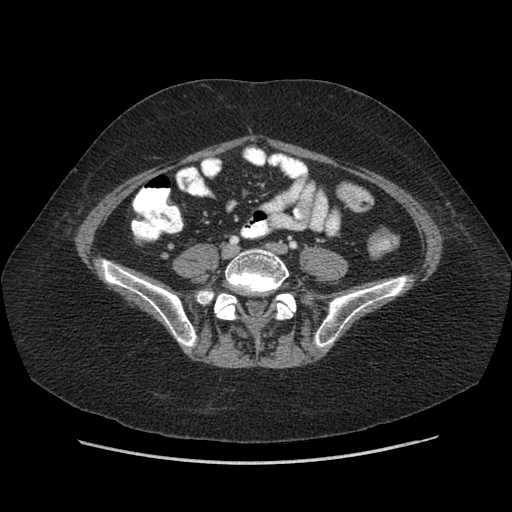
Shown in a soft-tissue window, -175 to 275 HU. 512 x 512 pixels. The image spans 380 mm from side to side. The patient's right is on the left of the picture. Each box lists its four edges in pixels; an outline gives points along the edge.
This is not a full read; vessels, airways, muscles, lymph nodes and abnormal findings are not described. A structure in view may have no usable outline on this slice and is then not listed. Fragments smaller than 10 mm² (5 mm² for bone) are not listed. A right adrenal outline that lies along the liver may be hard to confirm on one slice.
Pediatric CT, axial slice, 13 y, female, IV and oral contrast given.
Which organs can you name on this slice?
Small intestine and large intestine.
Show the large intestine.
Outline (161, 173) (170, 175) (172, 180) (171, 196) (182, 201) (185, 205) (187, 221) (179, 231) (163, 234) (151, 245) (141, 245) (131, 235) (134, 218) (132, 209) (134, 195) (142, 183); left=335, top=180, right=374, bottom=212; left=367, top=225, right=400, bottom=262.
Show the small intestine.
At left=176, top=167, right=214, bottom=198; left=200, top=157, right=222, bottom=179; left=226, top=198, right=235, bottom=212; outline (247, 144) (259, 146) (267, 155) (281, 152) (306, 164) (309, 178) (323, 186) (329, 202) (340, 211) (340, 233) (336, 238) (328, 239) (324, 233) (314, 234) (309, 228) (303, 231) (272, 230) (264, 237) (256, 239) (247, 239) (241, 235) (241, 228) (251, 212) (287, 189) (293, 182) (277, 167) (257, 166) (247, 161) (242, 155) (242, 149).
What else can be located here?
- Bones: outline (104, 260) (176, 296) (195, 334) (192, 344) (187, 345) (179, 341) (170, 331) (163, 316) (142, 294) (136, 290) (129, 290) (117, 283) (108, 281) (105, 278) (105, 270) (102, 264); left=198, top=292, right=212, bottom=304; left=214, top=294, right=236, bottom=319; left=226, top=250, right=288, bottom=291; left=276, top=294, right=295, bottom=319; outline (402, 277) (405, 278) (405, 281) (397, 293) (364, 306) (346, 322) (338, 336) (331, 343) (323, 345) (317, 344) (316, 334) (330, 313) (331, 302) (342, 296) (372, 288)
- Skin surface: outline (213, 78) (249, 82) (305, 79) (339, 84) (382, 103) (402, 117) (428, 143) (511, 258) (510, 293) (499, 332) (481, 375) (470, 388) (417, 415) (357, 433) (292, 443) (235, 445) (171, 439) (130, 429) (70, 405) (33, 379) (18, 349) (1, 292) (1, 272) (10, 255) (65, 177) (115, 119) (160, 90) (184, 82)